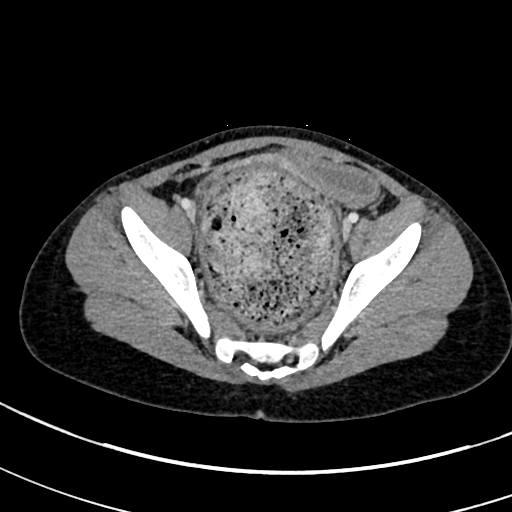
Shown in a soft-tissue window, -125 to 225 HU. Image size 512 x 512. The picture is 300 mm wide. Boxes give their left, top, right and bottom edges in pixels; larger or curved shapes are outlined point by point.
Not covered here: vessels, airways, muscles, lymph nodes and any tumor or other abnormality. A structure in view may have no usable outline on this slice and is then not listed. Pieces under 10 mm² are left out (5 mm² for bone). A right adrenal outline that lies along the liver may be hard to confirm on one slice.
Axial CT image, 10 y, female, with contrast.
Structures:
Bladder: outline (285, 148) (366, 170) (377, 180) (379, 195) (374, 201) (363, 206) (353, 206) (344, 203) (283, 155) (280, 152)
Rectum: outline (253, 163) (282, 166) (318, 191) (334, 210) (340, 237) (338, 279) (329, 304) (298, 328) (277, 335) (248, 329) (221, 309) (208, 292) (200, 259) (197, 216) (202, 191) (224, 172)
Uterus with cervix: outline (267, 152) (274, 152) (281, 155) (294, 164) (297, 169) (293, 171) (284, 165) (276, 162) (255, 162) (251, 159) (251, 156) (255, 154)
Bone: outline (125, 207) (131, 208) (159, 240) (188, 261) (194, 275) (199, 301) (207, 317) (209, 334) (206, 337) (197, 331) (187, 314) (135, 252) (122, 223) (121, 213); outline (224, 338) (233, 342) (261, 342) (281, 344) (291, 348) (291, 350) (284, 353) (277, 360) (271, 360) (271, 357) (267, 354) (264, 360) (260, 360) (258, 358) (253, 357) (247, 351) (242, 349) (235, 349) (233, 351) (231, 360) (229, 362) (226, 362) (220, 359) (216, 353) (216, 346) (218, 341); outline (309, 343) (315, 345) (317, 348) (317, 355) (313, 362) (305, 368) (297, 369) (279, 378) (272, 376) (263, 380) (260, 379) (257, 375) (250, 375) (246, 373) (241, 368) (242, 365) (245, 363) (253, 366) (261, 372) (271, 372) (284, 366) (287, 366) (289, 368) (296, 368) (300, 362) (299, 349); outline (413, 223) (417, 223) (421, 231) (409, 261) (324, 349) (322, 337) (334, 317) (353, 267) (385, 249)
Body surface (skin): outline (252, 125) (292, 126) (333, 136) (399, 168) (439, 195) (484, 244) (510, 286) (510, 357) (484, 382) (455, 397) (367, 421) (313, 426) (157, 409) (82, 385) (38, 362) (22, 338) (19, 305) (30, 266) (58, 224) (97, 187) (116, 174) (210, 134)